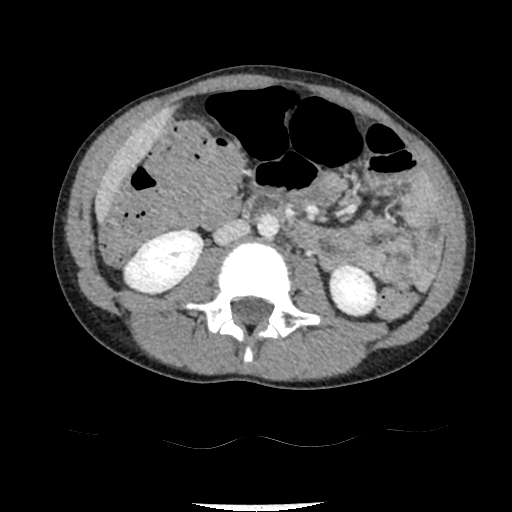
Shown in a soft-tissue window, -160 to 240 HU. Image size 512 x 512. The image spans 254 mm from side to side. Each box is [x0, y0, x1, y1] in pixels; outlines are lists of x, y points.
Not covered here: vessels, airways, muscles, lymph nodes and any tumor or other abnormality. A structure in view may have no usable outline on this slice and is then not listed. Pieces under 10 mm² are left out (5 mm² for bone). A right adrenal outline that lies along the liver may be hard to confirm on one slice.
Axial CT image, girl aged 8, with intravenous contrast.
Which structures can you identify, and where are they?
Liver at outline 173,104 178,105 145,154 118,183 111,194 107,213 103,220 99,222 95,214 95,198 100,180 110,160 134,130 153,115; about 6.2 cm² on this slice. Large intestine at outline 274,84 295,90 300,99 318,95 348,108 355,116 363,138 360,155 343,167 327,168 290,145 277,159 249,161 245,169 243,201 234,217 210,231 181,226 161,231 145,239 119,270 105,265 98,242 98,226 108,215 111,198 121,181 148,153 169,122 175,118 193,119 203,124 213,137 219,137 224,131 203,111 205,96; [375, 286, 420, 322]; about 57.6 cm² on this slice. Right kidney at outline 178,229 196,232 203,242 199,257 187,275 172,288 161,293 149,294 129,287 122,274 129,258 151,238; about 9.0 cm² on this slice. Duodenum: outline 259,192 275,196 282,201 284,209 283,215 285,217 292,218 294,221 293,226 289,230 286,231 282,229 280,221 271,212 261,213 254,222 251,222 243,217 242,209 246,201 249,197; about 2.6 cm² on this slice. Small intestine at outline 289,150 293,150 321,168 344,176 349,182 348,188 327,208 315,205 295,207 270,191 246,190 246,177 254,165 279,160; outline 371,120 391,126 407,142 423,166 441,207 445,226 441,260 425,292 414,287 404,290 383,283 364,268 348,261 341,261 325,272 313,251 285,236 294,227 296,219 324,228 342,228 368,210 398,227 404,226 394,195 367,194 360,189 359,176 366,151 363,130; about 40.6 cm² on this slice. The left kidney is at [329, 264, 377, 316]; about 4.9 cm² on this slice. The skeleton is at outline 248,243 268,246 281,257 289,282 287,295 292,305 301,312 318,316 318,323 300,324 283,336 279,333 276,337 260,335 269,325 274,304 255,295 235,296 229,305 231,319 243,334 240,340 231,334 222,334 219,330 211,331 207,313 203,309 187,306 207,304 218,296 221,291 219,276 225,259 238,246; [244, 348, 251, 361]. Outer skin contour at outline 243,65 270,65 318,72 367,92 425,136 457,176 467,197 474,225 475,252 469,287 457,315 442,336 422,355 400,369 375,379 322,389 286,389 245,381 184,381 141,367 109,350 89,334 68,305 54,266 52,233 60,188 82,143 110,115 141,96 208,72.